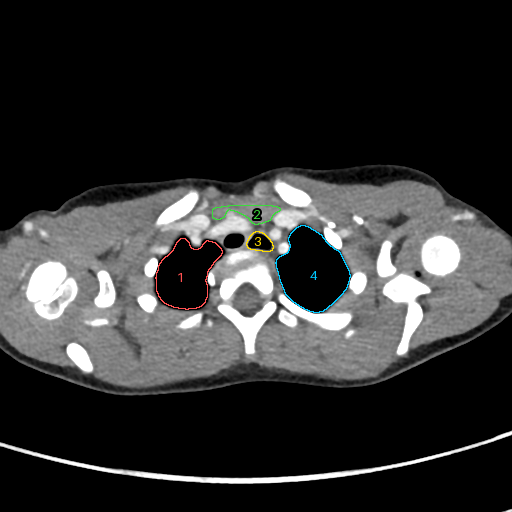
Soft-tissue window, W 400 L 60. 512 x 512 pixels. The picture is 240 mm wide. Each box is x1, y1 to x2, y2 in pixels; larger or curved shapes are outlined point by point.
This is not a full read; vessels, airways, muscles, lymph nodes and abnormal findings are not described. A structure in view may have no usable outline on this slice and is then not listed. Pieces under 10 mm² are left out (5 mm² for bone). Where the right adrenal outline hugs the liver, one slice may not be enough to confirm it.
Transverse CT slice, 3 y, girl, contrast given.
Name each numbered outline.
1: right lung
2: thymus
3: esophagus
4: left lung
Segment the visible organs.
The right lung is at outline [180, 238, 185, 238, 194, 249, 199, 248, 208, 240, 215, 242, 222, 250, 221, 255, 207, 272, 205, 302, 196, 308, 185, 309, 168, 305, 160, 299, 156, 291, 155, 277, 158, 265]; area 7.2 cm². The thymus is at outline [228, 205, 272, 205, 279, 207, 280, 210, 276, 212, 270, 220, 258, 224, 252, 223, 244, 215, 229, 209, 224, 217, 220, 219, 215, 219, 212, 217, 213, 208]; area 1.9 cm². Esophagus at x1=246 y1=231 x2=273 y2=251. The left lung is at outline [300, 225, 315, 230, 338, 250, 350, 274, 343, 293, 319, 312, 304, 309, 285, 294, 276, 268, 276, 259, 289, 249, 290, 233]; area 9.8 cm². Bone at outline [48, 261, 59, 262, 65, 268, 66, 278, 72, 278, 77, 287, 74, 298, 61, 314, 53, 319, 42, 317, 35, 310, 34, 303, 30, 301, 26, 295, 26, 290, 34, 270]; outline [71, 343, 76, 343, 85, 350, 92, 365, 92, 369, 90, 371, 83, 370, 67, 354, 67, 347]; x1=87 y1=319 x2=107 y2=325; outline [101, 270, 107, 272, 109, 275, 115, 293, 113, 302, 111, 305, 107, 307, 98, 307, 94, 302, 100, 290, 97, 274]; x1=138 y1=294 x2=156 y2=312; x1=144 y1=258 x2=157 y2=277; outline [190, 192, 195, 192, 197, 194, 197, 200, 193, 207, 185, 215, 175, 219, 168, 224, 157, 224, 158, 218, 168, 207]; x1=179 y1=314 x2=201 y2=328; outline [269, 301, 275, 304, 275, 309, 257, 331, 253, 345, 253, 353, 246, 353, 243, 335, 237, 327, 218, 309, 218, 306, 222, 304, 227, 304, 242, 316, 253, 317]; outline [257, 264, 263, 264, 267, 268, 272, 281, 272, 290, 268, 294, 264, 294, 251, 282, 244, 281, 234, 290, 227, 300, 224, 300, 219, 292, 222, 282, 227, 278, 232, 278, 237, 272, 241, 270, 246, 270]; x1=227 y1=251 x2=252 y2=264; outline [277, 182, 283, 182, 296, 189, 301, 190, 309, 196, 311, 201, 306, 206, 295, 206, 289, 204, 280, 196, 276, 190, 275, 185]; outline [280, 295, 283, 295, 292, 303, 303, 310, 313, 314, 348, 313, 351, 317, 346, 325, 343, 327, 336, 330, 331, 330, 323, 328, 318, 324, 293, 313, 292, 315, 296, 319, 296, 324, 293, 326, 289, 326, 281, 321, 279, 318, 280, 312, 282, 310, 289, 314, 292, 313, 280, 301]; x1=324 y1=228 x2=341 y2=248; x1=350 y1=272 x2=366 y2=294; outline [385, 241, 391, 243, 391, 247, 389, 249, 389, 257, 391, 264, 396, 270, 393, 274, 383, 277, 379, 275, 377, 271, 377, 261, 382, 245]; outline [399, 274, 405, 274, 412, 277, 426, 285, 430, 290, 427, 293, 419, 294, 414, 299, 421, 308, 422, 318, 409, 338, 406, 351, 401, 354, 397, 353, 397, 348, 403, 335, 408, 304, 406, 302, 395, 302, 383, 292, 384, 286]; outline [438, 235, 442, 235, 451, 239, 456, 244, 460, 254, 457, 266, 452, 271, 444, 275, 430, 273, 426, 270, 422, 263, 421, 253, 423, 245, 428, 239]. Body surface (skin): outline [365, 164, 391, 164, 423, 172, 510, 230, 509, 319, 398, 375, 358, 387, 260, 381, 186, 393, 113, 395, 53, 377, 1, 353, 1, 227, 106, 184, 175, 178, 235, 180, 279, 167, 334, 168].